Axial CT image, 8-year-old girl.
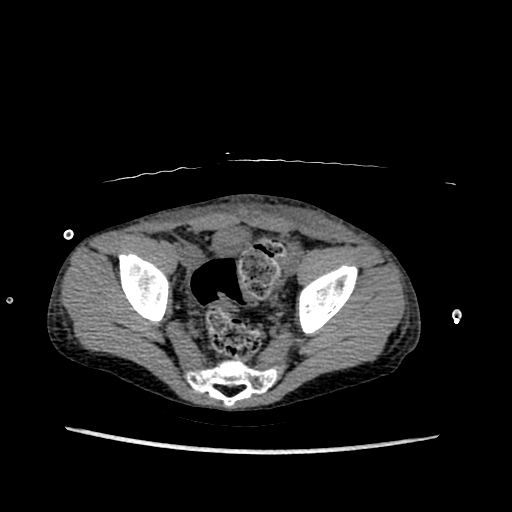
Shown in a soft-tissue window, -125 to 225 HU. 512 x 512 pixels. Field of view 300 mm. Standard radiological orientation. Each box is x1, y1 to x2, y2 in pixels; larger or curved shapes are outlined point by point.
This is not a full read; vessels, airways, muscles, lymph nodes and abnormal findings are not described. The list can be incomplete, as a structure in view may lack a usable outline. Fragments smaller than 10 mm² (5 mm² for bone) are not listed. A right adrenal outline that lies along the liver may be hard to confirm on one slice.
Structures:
Large intestine: outline [264, 237, 280, 238, 290, 246, 290, 251, 279, 259, 282, 273, 269, 296, 255, 305, 200, 307, 188, 289, 187, 280, 191, 271, 211, 257, 235, 256, 257, 239]
Urinary bladder: x1=212 y1=224 x2=250 y2=251
Rectum: x1=204 y1=308 x2=262 y2=360
Bones: x1=119 y1=254 x2=168 y2=321; outline [228, 362, 240, 362, 246, 368, 258, 372, 272, 369, 275, 371, 275, 379, 264, 391, 255, 391, 248, 397, 237, 399, 232, 404, 227, 405, 222, 399, 210, 395, 208, 391, 195, 389, 185, 376, 186, 372, 189, 370, 196, 370, 200, 373, 206, 370, 213, 370, 223, 363] with a hole [214, 382, 230, 384, 244, 383, 247, 385, 247, 388, 232, 398, 227, 398, 211, 387, 210, 385]; x1=299 y1=266 x2=356 y2=333
Skin surface: outline [232, 194, 268, 194, 316, 206, 370, 234, 399, 261, 415, 292, 421, 325, 415, 345, 392, 371, 365, 383, 282, 407, 260, 411, 216, 411, 176, 403, 103, 371, 85, 367, 54, 346, 46, 323, 48, 304, 56, 277, 76, 241, 153, 212]